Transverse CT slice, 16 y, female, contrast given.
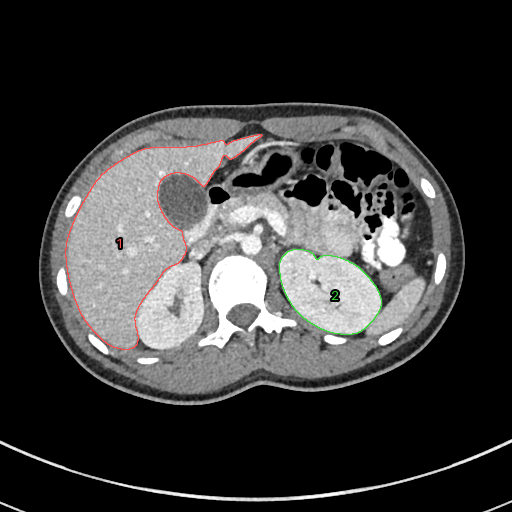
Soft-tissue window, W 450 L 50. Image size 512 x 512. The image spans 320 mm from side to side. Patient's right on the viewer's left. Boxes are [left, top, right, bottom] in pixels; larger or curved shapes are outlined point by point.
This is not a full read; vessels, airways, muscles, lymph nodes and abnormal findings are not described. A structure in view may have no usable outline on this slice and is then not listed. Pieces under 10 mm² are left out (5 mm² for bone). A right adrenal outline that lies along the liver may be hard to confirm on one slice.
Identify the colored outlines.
1: liver
2: left kidney
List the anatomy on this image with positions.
The spinal canal is at [226, 303, 259, 327]. The liver is at outline 257,134 262,135 235,157 229,159 224,155 204,186 179,172 171,173 160,181 157,191 159,206 167,220 182,231 186,251 178,263 162,273 139,305 134,318 137,344 129,349 107,344 91,329 78,309 65,257 70,228 95,181 115,163 144,148 196,146 219,140 227,144. Gallbladder: [159, 174, 206, 228]. Spleen: outline 417,277 423,279 424,289 417,304 408,317 397,326 379,335 371,337 366,336 366,329 375,320 383,308 410,280. The stomach is at [223, 149, 299, 192]. Pancreas: outline 259,190 268,190 273,193 285,206 287,216 286,217 276,211 268,209 261,205 244,204 235,207 223,218 221,219 219,217 220,210 223,207 230,205 234,201 236,193 246,193. Duodenum: outline 220,184 229,189 233,196 233,200 229,204 224,205 220,208 217,213 215,224 210,232 197,243 189,246 186,243 184,231 194,228 204,219 208,210 208,200 206,196 206,191 210,186. Small intestine: outline 306,173 327,179 341,178 365,192 382,182 395,192 411,190 418,205 406,260 378,270 363,260 358,244 349,256 342,256 318,254 285,240 288,209 278,192. The large intestine is at outline 336,140 355,142 384,155 407,172 410,180 409,187 406,190 395,190 387,181 380,181 370,190 365,190 342,177 328,177 318,168 302,163 298,151 300,148 316,147; [378, 262, 416, 292]. Left adrenal gland at [277, 239, 290, 247]. Right kidney: outline 189,261 197,262 201,269 200,291 203,301 201,323 179,347 169,349 150,347 140,338 137,313 164,273. Left kidney at outline 292,249 308,250 317,259 322,255 337,256 358,266 376,286 381,298 381,306 374,319 357,333 340,334 321,329 303,318 291,305 280,280 280,259. Bones: [56, 268, 67, 294]; [65, 196, 80, 216]; [88, 334, 108, 353]; [138, 357, 157, 364]; outline 233,255 247,257 263,271 266,277 263,298 266,309 271,314 276,315 278,312 281,318 291,319 296,323 293,326 283,326 279,332 274,329 267,332 260,325 249,331 248,328 261,310 252,303 237,303 225,316 228,321 242,330 234,331 221,347 213,344 201,346 198,343 200,340 215,332 219,325 218,311 211,301 208,289 210,278 214,267 225,257; [324, 335, 345, 344]; [378, 328, 401, 345]; [421, 179, 435, 197]; [434, 253, 445, 283]. Skin surface: outline 273,102 320,102 373,110 390,120 432,164 455,202 465,250 461,285 445,321 430,341 401,365 364,381 334,389 298,391 260,385 211,403 178,405 138,397 101,381 65,347 48,317 40,291 38,264 42,235 60,188 98,144 140,116 180,106.